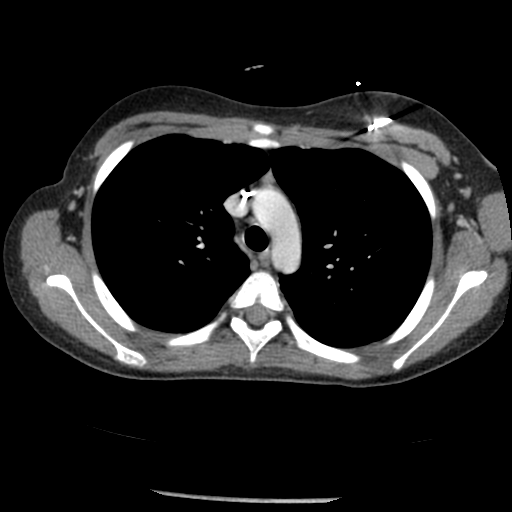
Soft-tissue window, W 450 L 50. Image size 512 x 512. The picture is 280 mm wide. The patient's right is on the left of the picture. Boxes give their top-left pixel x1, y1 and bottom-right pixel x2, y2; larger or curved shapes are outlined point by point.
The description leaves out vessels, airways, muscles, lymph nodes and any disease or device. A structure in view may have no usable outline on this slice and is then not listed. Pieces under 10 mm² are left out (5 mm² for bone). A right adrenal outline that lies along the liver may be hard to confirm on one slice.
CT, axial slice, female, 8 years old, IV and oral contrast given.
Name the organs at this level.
Right lung, spinal canal, esophagus and left lung.
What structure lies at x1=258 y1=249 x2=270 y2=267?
Esophagus.
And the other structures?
- Right lung: outline [170, 134, 222, 144, 243, 144, 261, 150, 268, 158, 267, 170, 263, 174, 229, 194, 221, 204, 233, 223, 231, 240, 249, 262, 249, 273, 206, 323, 190, 331, 154, 329, 132, 318, 106, 284, 92, 241, 92, 210, 100, 187, 132, 150] with a hole [198, 235, 206, 244, 202, 250, 194, 246]
- Spinal canal: x1=246 y1=304 x2=267 y2=324
- Left lung: outline [290, 147, 301, 150, 355, 148, 368, 152, 405, 175, 427, 209, 431, 254, 425, 279, 403, 320, 379, 339, 349, 347, 320, 341, 300, 324, 280, 286, 282, 277, 294, 274, 301, 267, 304, 249, 298, 210, 274, 176, 271, 165, 273, 152]
- Bones: outline [56, 274, 64, 275, 69, 279, 72, 289, 79, 303, 87, 314, 108, 336, 122, 346, 142, 355, 145, 358, 145, 363, 143, 365, 133, 365, 131, 363, 119, 359, 117, 357, 117, 350, 113, 343, 90, 323, 80, 311, 73, 298, 64, 289, 57, 286, 49, 286, 46, 283, 46, 280, 49, 276]; outline [125, 143, 131, 144, 127, 152, 117, 162, 100, 184, 97, 187, 95, 187, 94, 182, 102, 164, 112, 152]; outline [95, 276, 105, 285, 112, 297, 128, 318, 133, 329, 129, 330, 121, 326, 107, 312, 95, 290]; outline [210, 325, 213, 326, 209, 331, 209, 335, 207, 338, 203, 341, 188, 345, 174, 345, 172, 343, 172, 341, 176, 338, 186, 336]; outline [234, 317, 242, 320, 246, 326, 253, 331, 259, 331, 267, 323, 275, 320, 277, 320, 280, 323, 281, 328, 256, 352, 255, 357, 252, 361, 250, 357, 251, 350, 231, 326, 232, 318]; x1=233 y1=273 x2=282 y2=310; x1=250 y1=139 x2=278 y2=146; x1=255 y1=124 x2=271 y2=133; outline [288, 318, 291, 319, 302, 331, 314, 340, 331, 348, 346, 352, 352, 355, 355, 358, 355, 360, 352, 362, 334, 361, 303, 349, 298, 345, 298, 342, 288, 322]; outline [429, 281, 433, 283, 433, 288, 429, 303, 423, 315, 409, 333, 400, 339, 389, 342, 413, 309]; outline [470, 271, 484, 271, 487, 275, 481, 283, 467, 289, 456, 300, 441, 324, 425, 341, 421, 343, 406, 357, 403, 363, 398, 368, 396, 368, 393, 365, 395, 361, 411, 349, 435, 325, 443, 315, 452, 301, 460, 278, 465, 273]; outline [403, 164, 410, 165, 414, 168, 426, 182, 433, 198, 435, 207, 434, 214, 431, 213, 424, 198, 405, 172]
- Skin surface: outline [164, 85, 190, 86, 242, 102, 270, 106, 304, 105, 352, 92, 383, 91, 407, 96, 438, 111, 491, 163, 510, 210, 510, 299, 495, 332, 472, 351, 442, 367, 407, 381, 372, 387, 222, 379, 130, 379, 94, 369, 50, 344, 26, 321, 8, 291, 1, 275, 1, 240, 20, 206, 31, 194, 61, 174, 72, 151, 101, 114, 134, 92]